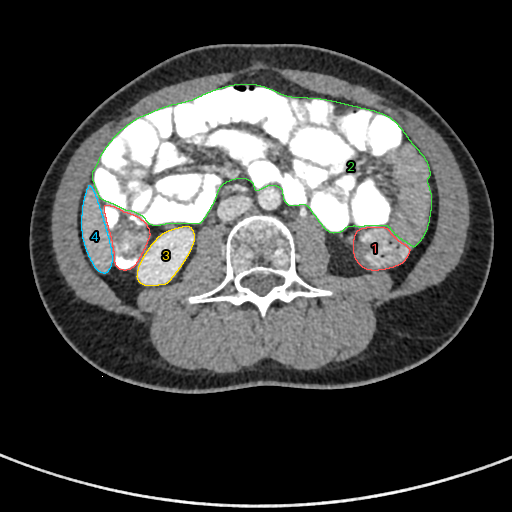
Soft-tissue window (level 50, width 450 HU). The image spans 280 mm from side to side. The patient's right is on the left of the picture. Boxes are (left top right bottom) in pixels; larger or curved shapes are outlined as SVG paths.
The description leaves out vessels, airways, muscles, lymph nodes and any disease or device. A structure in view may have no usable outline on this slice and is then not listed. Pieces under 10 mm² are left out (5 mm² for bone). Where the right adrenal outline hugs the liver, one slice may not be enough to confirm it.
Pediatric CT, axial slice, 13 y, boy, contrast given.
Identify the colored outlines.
1: large intestine
2: small intestine
3: right kidney
4: liver
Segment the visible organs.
[{"structure": "liver", "location": ["(81 185 112 273)"]},
{"structure": "small intestine", "location": ["outline M234 84H256L287 96L336 101L374 110L394 120L424 156L430 171L427 182L431 210L421 240L413 247L386 225H354L340 232H329L306 205H288L279 187L268 185L255 190L245 178L224 183L200 223L152 225L141 215L99 197L92 171L105 147L121 129L159 108Z"]},
{"structure": "large intestine", "location": ["(104 205 150 270)", "(353 227 410 270)"]},
{"structure": "right kidney", "location": ["(136 226 194 285)"]},
{"structure": "bones", "location": ["outline M251 216H267L282 223L293 241L297 276L307 285L328 290L331 294L313 297L298 295L288 302L276 298L270 302L264 315L249 300L238 305L227 300L191 303L188 299L190 297L215 289L225 279L228 237L239 222Z with a hole M254 270L281 274L285 282L260 297L239 284L242 276Z"]},
{"structure": "skin surface", "location": ["outline M212 44H306L346 54L402 82L459 137L477 165L487 190L493 216V253L485 285L471 315L459 332L432 357L392 377L356 387L302 389L268 384L214 393H174L142 387L106 374L81 357L60 334L42 302L30 261L32 209L52 161L82 121L125 84L167 58Z"]}]